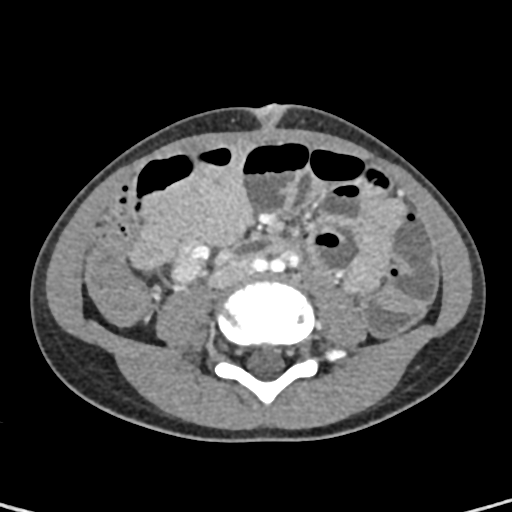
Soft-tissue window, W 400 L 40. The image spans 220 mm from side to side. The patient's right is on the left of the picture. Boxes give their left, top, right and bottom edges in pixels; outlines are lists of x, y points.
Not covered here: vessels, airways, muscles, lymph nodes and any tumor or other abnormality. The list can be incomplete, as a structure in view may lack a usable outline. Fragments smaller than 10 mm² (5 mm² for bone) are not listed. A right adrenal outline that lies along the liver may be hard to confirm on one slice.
Pediatric CT, axial slice, 6 y, boy, contrast given.
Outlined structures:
Large bowel: outline (126, 181) (131, 184) (129, 212) (134, 225) (134, 235) (127, 247) (127, 265) (148, 289) (153, 305) (144, 317) (123, 327) (108, 320) (94, 302) (86, 284) (85, 260) (92, 232) (98, 227) (106, 228) (111, 223) (110, 202); outline (407, 210) (412, 210) (421, 218) (433, 238) (438, 264) (437, 289) (424, 315) (417, 322) (396, 335) (377, 337) (366, 328) (361, 305) (367, 296) (376, 294) (388, 283) (390, 232); area 21.3 cm². Small bowel: outline (280, 141) (296, 141) (352, 153) (390, 177) (392, 186) (389, 194) (400, 200) (404, 209) (389, 230) (387, 267) (376, 287) (349, 294) (343, 288) (341, 271) (332, 275) (304, 273) (300, 269) (298, 254) (289, 248) (234, 259) (215, 267) (219, 249) (207, 244) (197, 245) (189, 253) (203, 261) (205, 266) (185, 283) (170, 276) (168, 263) (146, 271) (132, 265) (130, 247) (137, 234) (132, 214) (132, 186) (144, 162) (167, 154) (222, 144); area 56.9 cm². Bone: outline (310, 359) (314, 360) (316, 363) (317, 368) (315, 373) (311, 376) (297, 377) (284, 387) (269, 403) (261, 400) (254, 392) (236, 379) (221, 377) (215, 372) (216, 366) (222, 362) (225, 362) (241, 368) (261, 382) (272, 382) (292, 366); outline (263, 282) (284, 284) (305, 299) (311, 307) (314, 319) (314, 325) (306, 337) (290, 344) (263, 341) (239, 344) (224, 334) (218, 321) (221, 315) (233, 326) (238, 323) (225, 306) (229, 298) (250, 284); left=329, top=351, right=343, bottom=359. Body surface (skin): outline (269, 104) (307, 106) (350, 122) (404, 158) (451, 205) (475, 244) (485, 282) (483, 320) (469, 356) (449, 381) (422, 401) (374, 425) (326, 439) (239, 443) (202, 441) (155, 431) (92, 405) (71, 390) (52, 370) (33, 329) (30, 309) (32, 273) (50, 230) (73, 198) (97, 173) (151, 134) (209, 110).